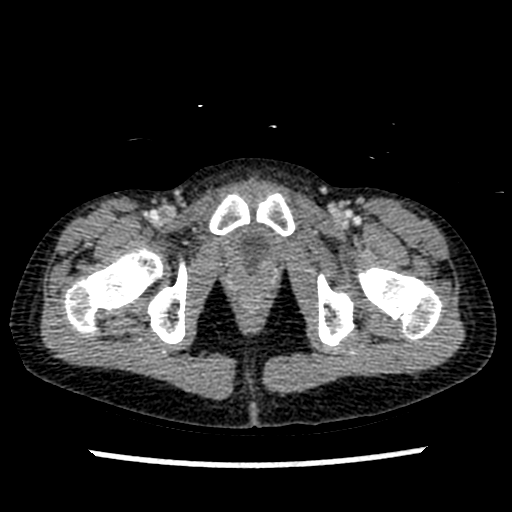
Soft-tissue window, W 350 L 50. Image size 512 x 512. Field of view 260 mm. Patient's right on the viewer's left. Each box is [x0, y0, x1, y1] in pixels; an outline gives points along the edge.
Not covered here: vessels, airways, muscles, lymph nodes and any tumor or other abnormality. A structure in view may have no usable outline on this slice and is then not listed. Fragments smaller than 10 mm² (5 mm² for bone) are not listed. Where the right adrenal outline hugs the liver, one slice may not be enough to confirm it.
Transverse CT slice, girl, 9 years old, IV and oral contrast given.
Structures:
| Structure | Location |
|---|---|
| Urinary bladder | [223, 225, 281, 273] |
| Rectum | [236, 297, 266, 330] |
| Right proximal femur | outline 141,250 151,250 159,257 162,264 161,276 128,303 112,309 99,307 92,316 96,326 95,332 86,335 77,333 66,310 65,298 68,290 85,278 104,270 119,258 |
| Left proximal femur | outline 367,268 389,270 421,281 441,302 441,313 434,327 420,339 410,339 401,329 404,320 402,318 394,319 364,293 358,274 |
| Other bones | [148, 264, 187, 343]; [209, 194, 249, 234]; [256, 193, 294, 236]; [317, 274, 353, 346] |
| Outer skin contour | outline 239,157 284,160 303,166 339,186 395,192 424,204 443,217 469,248 493,303 495,341 482,368 446,391 381,415 324,425 267,429 218,429 155,419 71,393 33,374 14,338 11,308 26,264 46,231 66,212 97,196 118,190 168,188 206,166 |